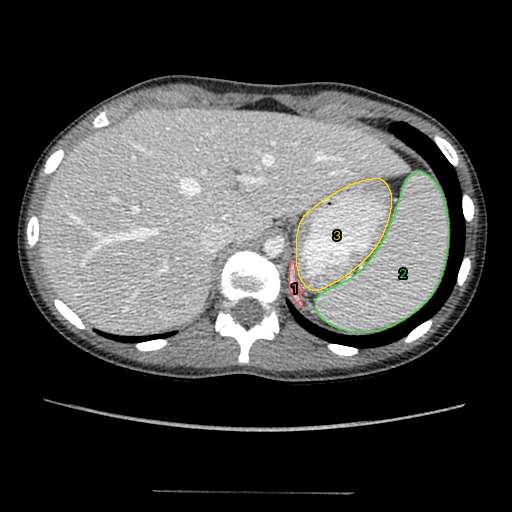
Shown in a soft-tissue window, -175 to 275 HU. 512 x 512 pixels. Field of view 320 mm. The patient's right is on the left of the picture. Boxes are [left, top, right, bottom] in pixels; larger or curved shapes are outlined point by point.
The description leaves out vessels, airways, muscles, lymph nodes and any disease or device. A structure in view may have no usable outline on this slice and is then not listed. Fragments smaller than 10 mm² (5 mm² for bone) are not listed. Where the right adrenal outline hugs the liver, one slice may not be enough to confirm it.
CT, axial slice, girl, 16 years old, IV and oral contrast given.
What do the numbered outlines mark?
1: left adrenal gland
2: spleen
3: stomach
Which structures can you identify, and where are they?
The spinal canal is at [233, 299, 262, 324]. Left lung at outline 397,122 404,122 426,136 439,149 455,173 461,193 463,216 461,262 455,282 439,308 398,339 371,347 335,343 301,325 293,311 318,328 334,334 372,336 391,330 417,314 438,291 448,267 452,222 446,192 428,161 391,130 392,125; 18.0 cm². The liver is at outline 178,108 271,112 346,126 378,139 397,154 409,170 398,175 376,175 345,183 299,213 276,217 261,234 221,247 211,260 205,299 187,321 151,333 122,333 105,329 75,312 59,296 48,278 40,251 46,198 62,162 83,141 134,113; 190.6 cm². The spleen is at outline 416,171 423,172 435,182 443,197 448,219 447,252 435,289 413,313 380,330 349,331 329,324 316,311 316,298 353,276 371,258 388,230 405,181; 43.5 cm². The stomach is at outline 371,178 383,180 391,193 390,213 379,242 348,274 324,288 309,289 301,281 296,266 296,235 301,219 336,191; 28.7 cm². Left adrenal gland at outline 291,260 293,260 294,262 295,278 303,289 301,293 298,293 302,302 302,306 300,306 294,300 289,289 289,266; 1.5 cm². Bones: [27, 216, 39, 245]; outline 60,149 63,151 63,157 61,161 53,171 46,173 44,170 47,160 53,153; outline 57,299 65,304 76,314 81,320 84,326 83,328 77,327 59,312 54,303 54,301; [94, 112, 108, 127]; [136, 339, 166, 351]; outline 273,311 277,317 279,328 278,331 273,333 273,337 271,339 256,339 248,350 248,360 246,362 240,362 238,360 240,354 240,345 237,340 231,336 223,336 215,328 218,315 220,313 228,313 235,323 239,324 246,331 248,331 254,326 259,325 264,317 269,316; [221, 251, 280, 308]; [328, 344, 357, 356]; outline 427,321 431,321 431,325 425,333 410,342 407,342 405,340 414,329; outline 437,136 449,143 454,149 458,158 458,161 455,165 449,161 436,143 435,138; [458, 258, 470, 285]; [462, 195, 474, 220]. Skin surface: outline 169,75 254,84 350,84 405,102 437,121 467,155 479,182 487,219 481,275 469,305 453,328 431,350 409,363 369,377 328,383 290,383 245,374 185,381 151,377 98,359 63,336 35,304 20,267 18,220 30,174 45,148 89,109 135,84.